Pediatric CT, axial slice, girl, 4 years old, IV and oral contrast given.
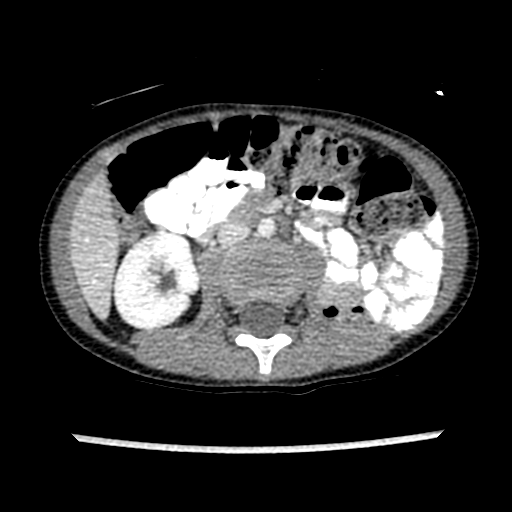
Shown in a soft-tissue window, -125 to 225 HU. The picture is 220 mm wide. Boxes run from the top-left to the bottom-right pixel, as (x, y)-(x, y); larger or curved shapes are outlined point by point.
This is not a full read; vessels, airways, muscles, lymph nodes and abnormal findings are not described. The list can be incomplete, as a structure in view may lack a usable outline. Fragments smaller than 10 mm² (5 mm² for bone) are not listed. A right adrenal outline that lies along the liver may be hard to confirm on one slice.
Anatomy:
Spinal canal at (242, 301)-(281, 337). Liver: outline (103, 168) (118, 233) (110, 309) (106, 320) (98, 318) (89, 308) (76, 279) (70, 249) (71, 222) (76, 204) (87, 185). Duodenum: outline (235, 210) (255, 211) (259, 214) (259, 222) (253, 226) (237, 222) (229, 222) (219, 229) (216, 234) (217, 241) (213, 246) (207, 247) (200, 245) (198, 243) (199, 238) (208, 229) (230, 212). The small intestine is at outline (234, 155) (251, 162) (265, 184) (275, 191) (289, 191) (303, 185) (338, 186) (347, 201) (348, 226) (366, 246) (384, 246) (427, 221) (439, 210) (443, 230) (442, 274) (435, 299) (417, 326) (404, 333) (390, 330) (372, 319) (365, 301) (353, 291) (325, 293) (323, 277) (326, 265) (319, 251) (293, 239) (267, 212) (233, 209) (196, 238) (158, 227) (150, 221) (146, 202) (155, 191) (191, 170) (203, 158) (223, 160). The large intestine is at outline (246, 113) (268, 113) (305, 120) (336, 132) (365, 138) (397, 152) (424, 179) (433, 194) (435, 210) (389, 241) (368, 244) (352, 228) (348, 198) (337, 184) (305, 183) (276, 190) (267, 184) (250, 159) (233, 153) (224, 159) (202, 156) (187, 171) (174, 175) (167, 184) (146, 198) (147, 218) (143, 229) (128, 247) (123, 248) (119, 243) (119, 227) (108, 178) (108, 166) (119, 152) (130, 142) (148, 134) (191, 122); (322, 301)-(368, 326). Right kidney: outline (157, 231) (175, 232) (188, 240) (198, 276) (198, 289) (194, 308) (186, 318) (142, 330) (132, 327) (119, 315) (114, 301) (114, 285) (120, 264) (131, 246). Skeleton at outline (279, 333) (285, 334) (291, 339) (291, 341) (280, 348) (274, 354) (271, 361) (270, 370) (268, 373) (260, 372) (260, 363) (258, 357) (251, 348) (239, 345) (235, 341) (235, 339) (240, 334) (249, 334) (259, 339) (269, 339). Outer skin contour at outline (208, 104) (250, 109) (305, 106) (355, 114) (413, 138) (442, 160) (466, 195) (475, 220) (479, 246) (472, 289) (452, 322) (429, 343) (390, 367) (366, 375) (298, 387) (217, 388) (169, 383) (120, 369) (76, 343) (54, 317) (40, 276) (40, 229) (56, 187) (81, 156) (107, 138) (158, 116).